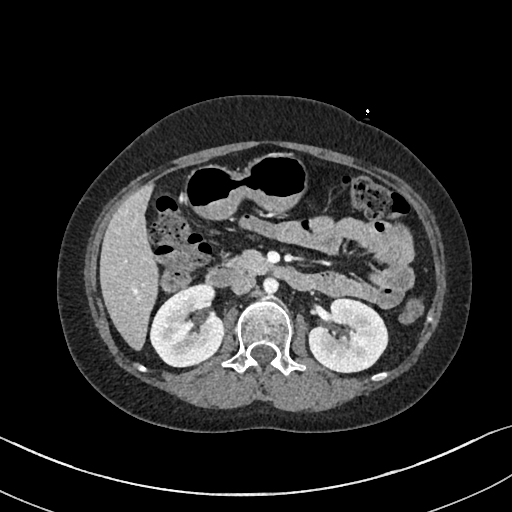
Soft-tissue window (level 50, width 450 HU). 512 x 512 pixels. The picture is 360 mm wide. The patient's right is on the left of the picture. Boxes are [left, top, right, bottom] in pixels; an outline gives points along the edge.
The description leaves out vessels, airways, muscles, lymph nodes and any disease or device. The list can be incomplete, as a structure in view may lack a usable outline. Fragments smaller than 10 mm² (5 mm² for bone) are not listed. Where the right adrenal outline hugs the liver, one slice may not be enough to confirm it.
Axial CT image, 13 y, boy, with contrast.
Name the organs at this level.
Liver, large bowel, right kidney, stomach, duodenum, pancreas, small bowel, vertebral canal and left kidney.
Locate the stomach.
Outline 271,153 296,156 307,172 307,186 302,198 286,212 270,213 254,200 242,199 227,218 208,219 188,205 184,188 188,175 195,168 214,164 241,172 256,158.
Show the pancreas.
Outline 244,249 258,251 272,264 272,266 262,274 253,273 239,266 236,262 236,257.
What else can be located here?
Liver: outline 147,184 153,184 153,187 144,220 158,281 145,338 136,350 110,317 102,292 100,264 104,236 110,221 120,206
Large bowel: outline 164,193 170,194 175,199 190,227 201,232 212,244 214,250 213,259 207,265 190,273 192,278 190,284 175,292 166,292 160,286 164,268 154,257 147,230 158,214 154,200; outline 343,174 349,174 353,177 367,176 377,184 399,192 410,203 412,208 411,213 408,216 393,219 385,219 382,217 374,220 367,219 350,203 350,189 339,182 339,177; outline 411,298 416,298 423,303 423,311 421,315 414,321 403,324 399,321 398,317
Right kidney: outline 197,285 209,285 213,289 213,297 207,304 188,314 193,324 189,331 199,331 207,317 214,314 223,324 223,337 217,350 205,360 193,365 173,366 160,357 151,343 152,322 157,311 169,298
Duodenum: outline 217,264 223,264 243,271 239,273 230,284 224,286 215,286 207,282 206,277 208,272
Small bowel: outline 244,212 273,223 323,215 331,215 336,222 343,217 352,217 364,222 384,220 402,223 409,229 413,243 414,258 409,264 414,276 412,286 403,293 399,304 387,308 351,295 330,296 313,288 294,289 284,279 273,277 270,271 277,265 292,265 302,273 332,270 356,282 363,282 371,270 386,266 348,238 342,241 338,255 332,256 260,235 238,224
Vertebral canal: outline 257,345 265,345 272,348 275,352 275,356 267,363 258,362 251,354 253,348
Left kidney: outline 337,299 350,299 365,304 380,316 386,327 387,344 376,360 365,369 353,372 336,371 321,363 311,351 309,336 317,326 324,327 341,342 350,339 351,328 348,325 337,324 333,320 331,305
Bone: [138, 366, 145, 371]; outline 262,301 276,304 287,315 291,328 288,354 294,362 304,366 304,369 294,369 288,374 284,374 271,364 277,354 266,343 257,343 250,350 250,355 256,361 256,365 248,366 241,372 222,365 223,362 233,358 239,351 240,341 237,326 242,313 252,304; [372, 373, 386, 380]
Body surface (skin): outline 246,94 308,98 368,122 400,142 425,165 444,188 461,218 471,256 471,296 461,341 430,389 411,406 388,419 355,429 323,433 281,429 200,433 172,429 139,419 113,404 90,384 70,353 60,320 56,276 64,233 84,193 131,142 164,117 205,100